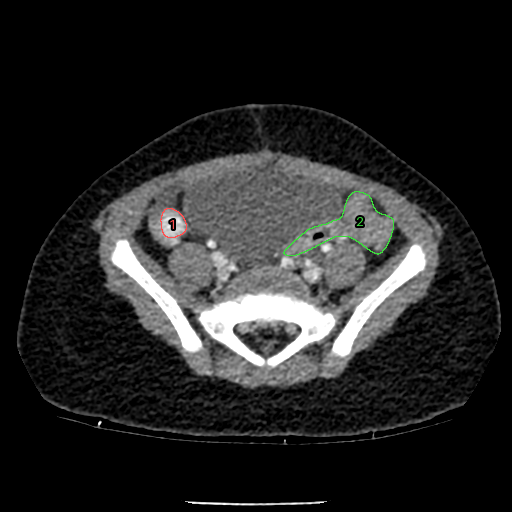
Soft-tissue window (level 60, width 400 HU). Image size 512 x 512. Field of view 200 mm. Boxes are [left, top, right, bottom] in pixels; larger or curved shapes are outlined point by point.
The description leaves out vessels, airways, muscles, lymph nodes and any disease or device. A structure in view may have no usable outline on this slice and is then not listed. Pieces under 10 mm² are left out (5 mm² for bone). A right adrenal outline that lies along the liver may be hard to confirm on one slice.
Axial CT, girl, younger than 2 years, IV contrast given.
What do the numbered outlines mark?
1: right kidney
2: large bowel
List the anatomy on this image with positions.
The right kidney is at [160, 208, 186, 237]. Bladder at outline 256,171 285,172 327,182 343,194 343,206 332,219 304,228 271,259 255,264 242,263 226,253 216,241 195,230 184,211 182,193 184,186 195,179. The large bowel is at outline 354,191 369,195 375,209 393,219 391,236 382,252 374,253 348,236 335,236 296,255 283,253 307,229 338,219 342,215 348,196. The bone is at outline 119,240 127,241 136,259 150,275 156,286 165,296 177,304 201,342 201,346 197,350 189,351 184,348 173,324 154,298 130,275 112,261 112,254; outline 276,294 312,305 324,315 331,314 335,321 322,338 307,343 274,366 267,363 268,359 297,338 302,330 297,323 282,319 253,319 236,323 232,327 234,335 250,351 264,360 262,365 257,365 214,338 199,319 203,311 243,296 251,298; outline 413,245 418,245 424,254 425,264 423,269 398,286 373,310 354,338 351,349 347,354 341,356 334,353 332,350 333,344 350,320 356,307 393,273. The body surface (skin) is at outline 264,102 310,106 356,124 429,179 462,213 488,263 499,304 497,336 470,393 456,407 432,419 396,429 344,437 189,436 93,419 52,403 37,387 26,367 18,344 17,327 32,265 54,224 98,177 168,129 211,110.